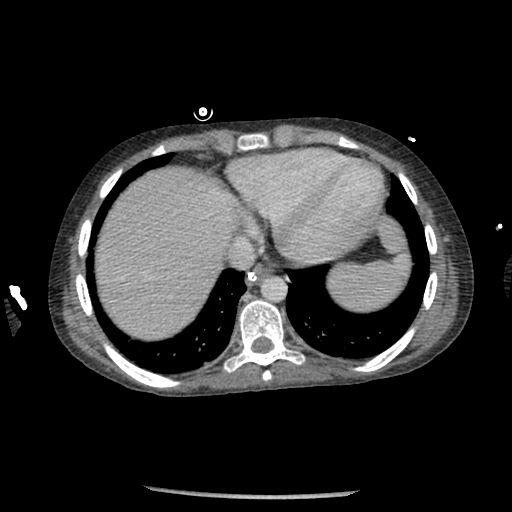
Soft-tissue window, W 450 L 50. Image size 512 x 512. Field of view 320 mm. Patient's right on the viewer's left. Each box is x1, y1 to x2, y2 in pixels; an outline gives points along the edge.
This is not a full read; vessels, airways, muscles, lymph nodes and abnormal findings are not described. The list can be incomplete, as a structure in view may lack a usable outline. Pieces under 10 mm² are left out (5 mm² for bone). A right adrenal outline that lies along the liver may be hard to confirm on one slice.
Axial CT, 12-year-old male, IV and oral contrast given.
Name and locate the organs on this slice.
- Spinal canal: x1=251 y1=337 x2=274 y2=352
- Right lung: outline [90, 259, 94, 292, 101, 311, 129, 341, 146, 344, 172, 339, 180, 334, 196, 319, 221, 274, 228, 269, 241, 272, 245, 290, 235, 306, 233, 327, 227, 344, 215, 357, 204, 360, 193, 369, 162, 373, 140, 366, 115, 345, 98, 320, 88, 284]; outline [165, 154, 171, 155, 170, 159, 166, 163, 142, 172, 141, 174, 131, 180, 117, 194, 107, 209, 105, 216, 93, 238, 93, 227, 96, 216, 106, 197, 119, 179, 127, 171, 144, 160, 154, 158, 157, 156, 162, 156]
- Left lung: outline [394, 177, 413, 205, 427, 248, 429, 271, 419, 307, 401, 335, 378, 353, 365, 357, 325, 353, 309, 344, 290, 321, 286, 310, 288, 288, 292, 282, 289, 272, 323, 269, 323, 287, 328, 298, 351, 314, 369, 315, 391, 305, 408, 286, 415, 264, 406, 230, 387, 208]
- Heart: outline [306, 147, 338, 148, 369, 158, 383, 169, 386, 192, 377, 219, 360, 247, 323, 263, 288, 268, 268, 259, 244, 232, 242, 214, 224, 176, 223, 164, 228, 158, 241, 154]
- Esophagus: x1=246 y1=264 x2=272 y2=285
- Liver: outline [165, 166, 186, 167, 215, 177, 229, 193, 240, 223, 225, 249, 223, 267, 193, 318, 167, 337, 148, 340, 122, 330, 107, 314, 96, 286, 95, 253, 102, 226, 122, 192, 140, 176]
- Spleen: outline [384, 213, 397, 222, 405, 234, 411, 259, 409, 274, 401, 291, 387, 304, 370, 311, 349, 310, 330, 295, 326, 283, 327, 275, 334, 266, 343, 262, 364, 264, 380, 260, 390, 262, 395, 258, 382, 245, 377, 234, 377, 223]
- Skeleton: outline [78, 275, 80, 275, 83, 278, 87, 288, 87, 293, 91, 305, 91, 312, 88, 315, 81, 306, 78, 297, 76, 289, 76, 278]; x1=78 y1=220 x2=90 y2=255; x1=100 y1=170 x2=121 y2=197; outline [105, 345, 109, 346, 125, 360, 136, 367, 178, 383, 168, 387, 157, 387, 145, 384, 135, 379, 126, 373, 110, 357]; x1=153 y1=146 x2=164 y2=154; outline [257, 300, 266, 302, 277, 310, 281, 319, 283, 346, 288, 350, 295, 350, 301, 354, 304, 358, 303, 362, 294, 363, 288, 359, 278, 358, 265, 365, 254, 361, 247, 361, 231, 371, 224, 367, 227, 361, 237, 357, 244, 349, 240, 316, 248, 304] with a hole [262, 335, 272, 341, 273, 348, 264, 354, 253, 352, 251, 349, 252, 342]; x1=237 y1=134 x2=266 y2=149; x1=262 y1=371 x2=271 y2=379; x1=338 y1=137 x2=356 y2=147; outline [412, 329, 413, 334, 407, 344, 387, 363, 371, 371, 361, 371, 356, 369, 358, 367, 364, 366, 375, 357, 390, 348]; x1=399 y1=174 x2=417 y2=203; x1=424 y1=273 x2=437 y2=308; x1=425 y1=225 x2=437 y2=253
- Outer skin contour: outline [301, 117, 339, 118, 376, 128, 405, 143, 435, 177, 463, 228, 473, 267, 471, 307, 458, 335, 430, 361, 392, 377, 347, 385, 192, 397, 168, 397, 131, 389, 97, 373, 77, 359, 54, 329, 48, 305, 48, 278, 60, 224, 75, 191, 92, 167, 121, 142, 156, 128, 190, 122, 211, 125, 218, 121]; x1=508 y1=263 x2=510 y2=277